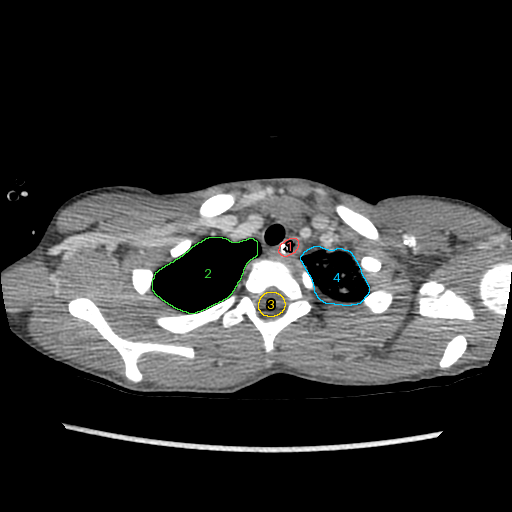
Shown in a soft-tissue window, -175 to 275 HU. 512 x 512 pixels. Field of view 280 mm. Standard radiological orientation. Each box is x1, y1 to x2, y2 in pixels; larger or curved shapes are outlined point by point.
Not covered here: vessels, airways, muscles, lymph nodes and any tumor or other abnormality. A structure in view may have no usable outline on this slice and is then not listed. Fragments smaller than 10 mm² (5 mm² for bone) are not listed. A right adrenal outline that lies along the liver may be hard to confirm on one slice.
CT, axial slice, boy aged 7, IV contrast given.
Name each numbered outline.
1: esophagus
2: right lung
3: spinal canal
4: left lung
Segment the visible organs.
Spinal canal: x1=258 y1=292 x2=285 y2=316
Right lung: outline [208, 237, 222, 237, 232, 242, 253, 238, 257, 241, 257, 255, 246, 264, 240, 280, 227, 298, 201, 311, 188, 313, 157, 296, 152, 290, 152, 279, 159, 269]
Left lung: outline [313, 246, 320, 246, 329, 250, 342, 248, 352, 253, 369, 286, 368, 294, 360, 303, 351, 305, 325, 303, 317, 297, 312, 280, 300, 260, 303, 252]
Esophagus: x1=278 y1=238 x2=299 y2=256
Bones: outline [78, 298, 90, 300, 118, 337, 133, 343, 157, 343, 189, 347, 193, 350, 193, 357, 158, 350, 142, 352, 136, 358, 135, 364, 141, 374, 141, 379, 138, 381, 130, 379, 125, 373, 125, 363, 117, 349, 88, 321, 74, 316, 69, 311, 68, 305, 70, 302]; x1=132 y1=269 x2=152 y2=294; outline [231, 297, 234, 300, 226, 310, 227, 312, 233, 310, 244, 297, 247, 297, 253, 304, 256, 316, 264, 323, 274, 322, 283, 317, 289, 305, 297, 301, 306, 301, 310, 309, 276, 334, 273, 339, 273, 347, 269, 351, 266, 350, 261, 332, 245, 312, 241, 314, 242, 319, 232, 325, 224, 326, 224, 314, 222, 313, 216, 319, 203, 323, 185, 333, 173, 332, 166, 329, 159, 322, 163, 317, 203, 312]; x1=170 y1=240 x2=191 y2=257; outline [218, 194, 230, 195, 232, 197, 233, 203, 229, 208, 211, 218, 215, 223, 213, 221, 207, 221, 207, 219, 200, 212, 200, 209, 202, 204, 207, 199]; x1=246 y1=260 x2=301 y2=299; x1=302 y1=272 x2=311 y2=288; outline [340, 206, 346, 207, 367, 218, 376, 229, 377, 236, 373, 239, 369, 238, 356, 231, 347, 224, 338, 213, 337, 209]; x1=361 y1=257 x2=381 y2=272; x1=365 y1=291 x2=391 y2=313; x1=419 y1=282 x2=473 y2=320; outline [458, 335, 462, 335, 465, 338, 466, 347, 464, 352, 449, 366, 442, 367, 439, 363, 443, 357, 445, 349, 448, 343]; x1=480 y1=264 x2=510 y2=313
Skin surface: outline [264, 178, 312, 180, 365, 200, 404, 195, 454, 198, 483, 209, 509, 226, 510, 303, 488, 359, 479, 367, 457, 375, 382, 386, 341, 386, 291, 375, 273, 375, 232, 393, 141, 393, 52, 359, 15, 333, 1, 300, 1, 271, 34, 247, 55, 213, 69, 199, 107, 186, 176, 193, 225, 182]